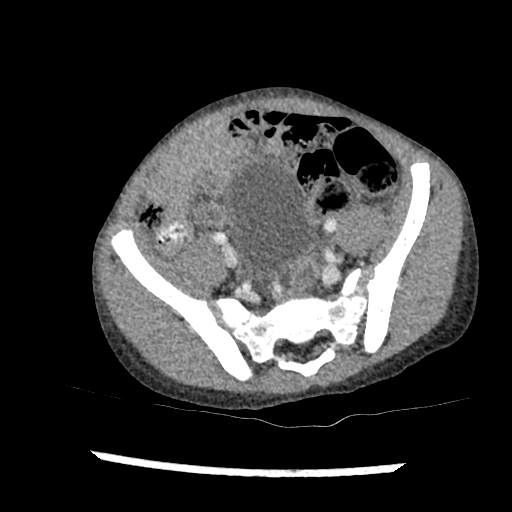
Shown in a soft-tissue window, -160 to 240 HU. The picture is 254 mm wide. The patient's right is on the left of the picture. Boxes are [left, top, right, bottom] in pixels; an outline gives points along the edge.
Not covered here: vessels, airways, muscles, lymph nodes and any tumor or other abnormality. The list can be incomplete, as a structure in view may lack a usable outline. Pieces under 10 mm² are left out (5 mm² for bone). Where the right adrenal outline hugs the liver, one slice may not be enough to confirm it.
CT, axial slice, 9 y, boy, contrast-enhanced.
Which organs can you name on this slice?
Large intestine, small intestine and urinary bladder.
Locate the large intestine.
At [135, 200, 165, 233]; [291, 256, 320, 291]; outline 357,124 370,129 392,154 400,170 399,183 387,195 371,199 359,198 336,216 326,218 315,227 310,219 309,203 316,186 325,176 343,177 332,151 332,141 339,132.
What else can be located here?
Small intestine: outline 254,106 352,119 354,123 340,129 330,142 341,176 321,176 306,194 284,162 265,156 248,159 227,178 222,200 226,227 203,229 189,237 171,257 161,255 154,247 153,237 166,219 167,207 158,200 144,197 153,169 169,152 206,128
Urinary bladder: outline 260,158 281,163 293,175 305,198 309,224 315,237 315,245 307,254 265,275 254,273 245,262 230,233 225,213 226,189 231,176 246,162
Bones: outline 122,230 131,231 139,252 166,281 189,297 205,301 216,323 235,342 251,374 246,379 241,380 229,373 186,319 145,287 128,269 112,245 113,236; outline 422,162 429,167 426,214 401,267 387,331 378,348 373,352 365,348 366,302 355,324 356,334 351,343 338,342 324,327 303,341 279,337 271,348 272,357 264,361 255,360 248,346 234,334 235,328 224,320 217,301 226,298 237,300 250,314 260,318 291,300 314,298 334,302 343,295 346,278 357,269 360,275 356,287 346,297 360,296 367,300 367,285 374,276 374,268 389,253 409,209 413,187 411,166; outline 329,348 332,349 334,353 333,358 323,363 315,373 308,376 292,369 283,369 278,364 279,361 277,359 283,360 285,362 306,364 317,359
Skin surface: outline 268,87 298,88 322,95 418,142 452,170 467,197 476,235 478,291 473,316 466,330 450,345 392,377 354,391 253,411 217,409 177,401 140,383 110,347 98,318 93,293 92,260 96,239 133,171 174,125 218,99